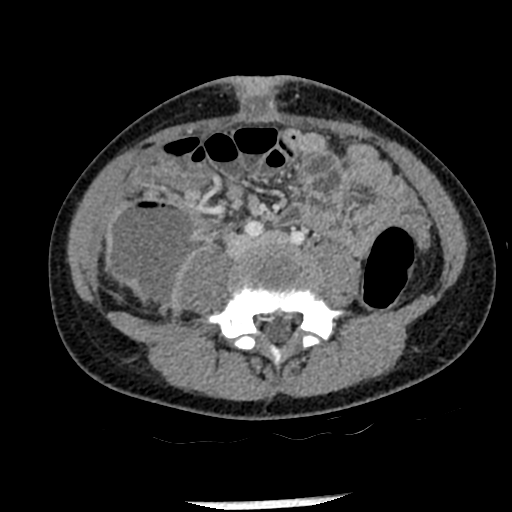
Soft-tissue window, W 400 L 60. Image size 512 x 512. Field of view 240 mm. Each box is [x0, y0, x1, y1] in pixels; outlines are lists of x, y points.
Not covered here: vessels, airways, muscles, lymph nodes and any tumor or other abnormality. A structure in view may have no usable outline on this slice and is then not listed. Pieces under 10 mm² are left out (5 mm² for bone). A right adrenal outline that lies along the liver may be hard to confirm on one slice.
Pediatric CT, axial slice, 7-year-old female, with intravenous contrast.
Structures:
| Organ or tissue | Where |
|---|---|
| Large intestine | outline 194,133 201,140 212,175 204,188 189,187 181,193 181,198 200,215 211,243 197,250 186,262 176,291 180,310 174,314 139,297 107,274 104,267 105,233 113,213 124,199 130,173 141,156 161,140; outline 388,224 398,225 411,234 416,247 416,263 410,280 395,305 387,311 379,312 366,308 360,300 359,292 364,260 370,243 374,235 |
| Small intestine | [183, 189, 201, 206]; outline 242,125 285,125 306,132 319,132 336,151 358,141 378,148 409,184 429,214 432,229 427,249 420,252 413,234 397,223 381,226 372,235 361,259 343,244 317,234 308,226 275,227 275,217 302,194 297,173 289,169 270,177 232,181 212,167 202,140 211,132 |
| Bones | outline 245,288 279,293 308,291 336,312 331,321 329,334 325,338 319,337 312,345 305,345 304,338 308,333 302,328 303,315 298,311 275,309 253,316 255,327 251,335 253,345 249,348 239,347 236,340 227,337 211,318 221,313 234,296 |
| Skin surface | outline 252,74 307,78 361,100 430,150 471,197 493,245 495,289 488,315 473,342 438,373 386,397 340,411 279,420 237,420 193,413 118,392 88,375 67,351 52,312 48,257 56,217 74,183 111,140 154,107 211,80 |